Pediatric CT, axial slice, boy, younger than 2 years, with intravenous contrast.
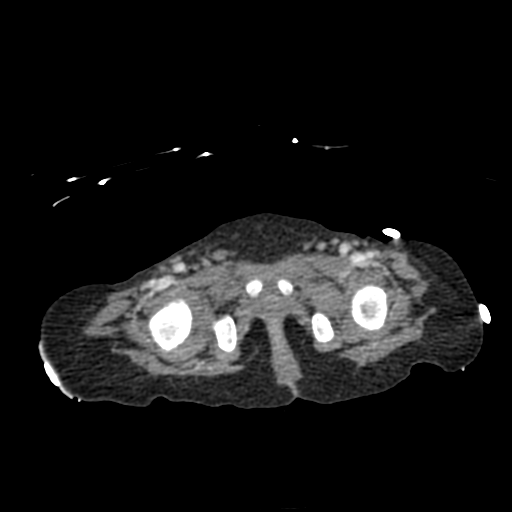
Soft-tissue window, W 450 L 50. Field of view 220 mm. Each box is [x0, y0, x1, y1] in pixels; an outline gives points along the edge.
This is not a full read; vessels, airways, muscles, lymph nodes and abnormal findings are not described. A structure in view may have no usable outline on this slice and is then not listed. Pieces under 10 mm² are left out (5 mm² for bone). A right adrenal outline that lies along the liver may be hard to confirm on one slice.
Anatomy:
The rectum is at [263, 312, 284, 327]. Prostate at [259, 293, 282, 312]. Right proximal femur at outline 175,299 183,299 187,302 192,318 191,328 184,341 177,347 167,351 162,349 153,338 149,329 149,322 152,316 162,306; 3.1 cm². Left proximal femur at outline 364,285 378,286 384,291 386,295 386,318 382,326 374,331 364,329 358,325 354,320 351,312 352,299 357,290; 2.6 cm². The other bones are at outline 227,316 231,318 233,321 236,331 235,346 231,351 228,352 218,345 216,333 213,327 216,322; [246, 280, 261, 295]; [278, 280, 292, 293]; [312, 313, 333, 342]. Skin surface at outline 266,213 302,218 353,234 400,235 446,252 465,275 485,313 483,336 476,354 456,369 419,367 393,386 370,395 329,403 298,402 273,408 169,400 126,405 78,399 56,386 42,362 39,338 44,316 58,298 82,286 126,278 227,222.